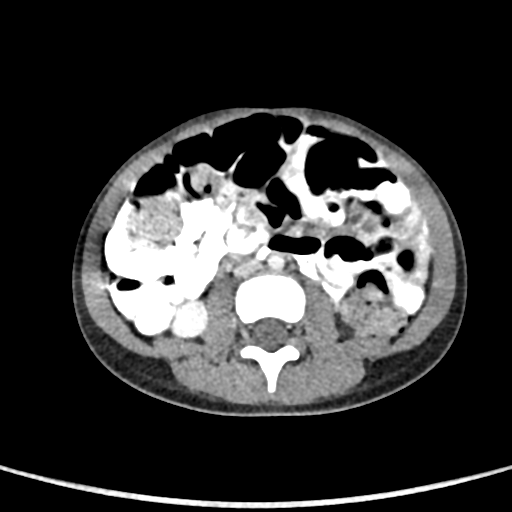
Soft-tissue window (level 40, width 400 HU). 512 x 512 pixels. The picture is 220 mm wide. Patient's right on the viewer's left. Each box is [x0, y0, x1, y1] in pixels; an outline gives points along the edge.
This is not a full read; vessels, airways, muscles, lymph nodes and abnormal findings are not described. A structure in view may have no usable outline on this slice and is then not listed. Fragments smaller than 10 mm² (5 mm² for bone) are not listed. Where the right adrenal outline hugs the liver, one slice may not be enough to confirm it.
Axial CT, 3 y, female, contrast given.
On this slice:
[{"structure": "small bowel", "location": ["outline 258,111 301,116 358,136 375,147 404,179 423,214 430,237 425,297 413,315 397,306 385,272 374,266 364,267 355,275 339,299 337,310 325,289 302,272 290,255 272,253 264,259 242,261 195,299 187,298 168,273 146,282 109,269 104,259 104,241 127,195 126,228 131,241 143,248 164,248 180,231 180,205 213,196 223,185 228,171 208,157 198,157 181,167 168,189 146,196 131,193 137,177 178,140"]},
{"structure": "large bowel", "location": ["outline 166,275 173,279 183,301 177,306 169,327 165,331 153,336 142,336 112,303 109,285 113,279 119,276 142,283 151,283", "outline 201,158 214,162 225,171 226,175 218,189 210,196 185,200 179,204 179,230 167,245 148,247 134,242 128,228 132,198 151,197 168,191 177,181 183,168", "outline 372,268 383,273 393,303 410,317 406,328 391,344 378,348 359,343 339,316 340,302 351,289 357,276 362,271"]},
{"structure": "right kidney", "location": ["[172, 300, 208, 338]"]},
{"structure": "bone", "location": ["outline 265,276 290,278 299,286 304,296 304,308 300,318 295,321 286,321 276,317 263,317 250,322 240,318 236,309 236,294 239,287 252,278", "outline 248,346 255,346 268,352 275,352 286,346 291,346 296,350 297,355 295,358 287,361 281,367 277,375 275,386 271,389 268,386 266,376 260,365 254,359 243,355 243,350"]},
{"structure": "body surface (skin)", "location": ["outline 290,106 338,114 390,140 431,177 445,197 459,229 467,268 465,307 449,348 424,375 406,387 358,407 319,415 216,415 174,405 135,389 105,367 92,352 76,317 72,266 78,236 88,211 106,183 131,156 185,122 222,110"]}]